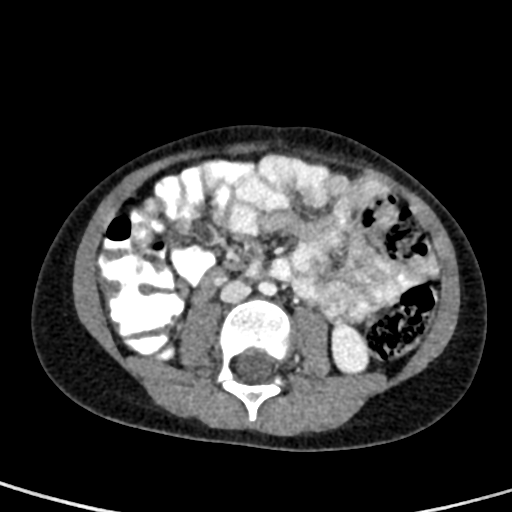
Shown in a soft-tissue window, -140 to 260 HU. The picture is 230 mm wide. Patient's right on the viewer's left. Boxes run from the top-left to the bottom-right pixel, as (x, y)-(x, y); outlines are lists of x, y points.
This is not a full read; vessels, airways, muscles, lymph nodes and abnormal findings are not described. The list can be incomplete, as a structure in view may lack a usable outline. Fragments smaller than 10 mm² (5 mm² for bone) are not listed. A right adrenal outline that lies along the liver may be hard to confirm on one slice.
CT, axial slice, female aged 5, with contrast.
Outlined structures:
The small intestine is at outline (271, 152) (326, 165) (333, 173) (341, 173) (352, 181) (366, 176) (383, 184) (385, 189) (368, 197) (356, 208) (356, 227) (371, 247) (392, 266) (400, 266) (434, 252) (439, 277) (431, 276) (404, 287) (359, 323) (333, 324) (318, 309) (307, 305) (284, 281) (241, 275) (236, 271) (210, 298) (200, 302) (184, 298) (176, 286) (170, 239) (133, 219) (132, 208) (154, 196) (156, 183) (161, 178) (180, 173) (190, 166) (213, 159) (256, 163); about 60.3 cm² on this slice. Large intestine at outline (122, 206) (127, 207) (129, 217) (135, 223) (168, 242) (175, 291) (186, 304) (181, 331) (174, 343) (177, 354) (169, 363) (142, 357) (125, 348) (116, 337) (104, 309) (96, 273) (96, 253) (106, 226); outline (385, 190) (395, 191) (412, 209) (430, 244) (430, 250) (426, 255) (394, 264) (373, 246) (359, 227) (356, 220) (359, 208); outline (432, 278) (439, 281) (440, 291) (435, 315) (424, 339) (414, 349) (397, 359) (382, 361) (373, 356) (364, 339) (368, 320) (409, 286); about 34.7 cm² on this slice. Left kidney at (331, 323)-(369, 373); about 3.1 cm² on this slice. The skeleton is at outline (250, 301) (266, 301) (274, 304) (287, 316) (289, 322) (287, 346) (280, 359) (265, 349) (252, 345) (233, 355) (227, 363) (232, 379) (240, 384) (268, 385) (274, 384) (277, 379) (280, 382) (276, 384) (280, 389) (279, 392) (266, 398) (258, 406) (254, 420) (250, 420) (246, 405) (226, 390) (223, 383) (218, 380) (224, 364) (220, 343) (224, 322) (235, 307). The outer skin contour is at outline (238, 124) (310, 126) (361, 142) (419, 181) (446, 208) (465, 234) (479, 265) (485, 289) (485, 342) (469, 387) (458, 402) (434, 423) (388, 443) (333, 451) (282, 451) (198, 441) (138, 429) (101, 417) (69, 398) (44, 370) (32, 338) (33, 295) (46, 253) (75, 206) (100, 181) (136, 156) (195, 132).